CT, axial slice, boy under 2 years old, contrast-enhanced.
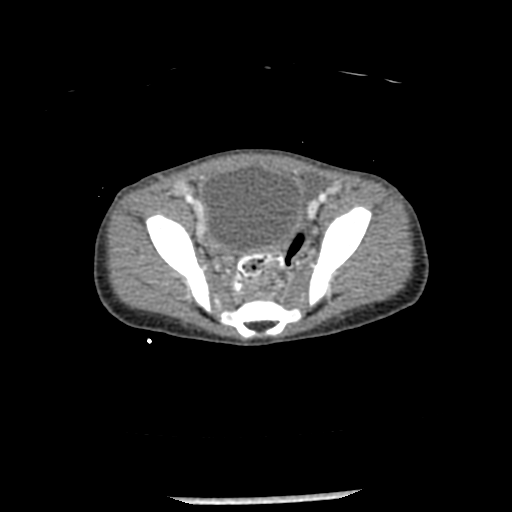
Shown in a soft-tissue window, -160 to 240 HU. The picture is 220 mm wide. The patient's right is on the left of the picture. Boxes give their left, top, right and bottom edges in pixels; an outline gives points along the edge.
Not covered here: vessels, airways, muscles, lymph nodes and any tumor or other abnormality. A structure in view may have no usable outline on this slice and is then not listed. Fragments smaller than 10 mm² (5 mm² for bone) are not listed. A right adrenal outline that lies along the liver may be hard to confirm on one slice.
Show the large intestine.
At left=167, top=181, right=193, bottom=199; outline (302, 222) (307, 229) (310, 242) (306, 253) (298, 265) (291, 270) (269, 270) (260, 274) (248, 285) (243, 301) (240, 304) (236, 304) (232, 299) (231, 280) (237, 258) (240, 255) (268, 252) (280, 247) (291, 237) (295, 229); 5.1 cm².
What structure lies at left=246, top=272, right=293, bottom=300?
Rectum.
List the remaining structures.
Urinary bladder: outline (250, 162) (271, 166) (300, 181) (302, 194) (297, 221) (290, 235) (272, 248) (257, 252) (229, 251) (214, 244) (208, 236) (198, 185) (215, 171); 13.9 cm²
Bones: outline (155, 215) (161, 215) (179, 224) (187, 233) (197, 263) (202, 269) (207, 284) (209, 310) (196, 300) (187, 279) (159, 254) (153, 244) (146, 222); outline (254, 301) (270, 301) (287, 311) (297, 310) (300, 316) (295, 321) (288, 322) (280, 332) (275, 334) (267, 333) (267, 331) (277, 325) (279, 323) (278, 320) (260, 319) (244, 321) (243, 325) (247, 329) (254, 332) (252, 335) (246, 337) (242, 335) (234, 326) (222, 321) (221, 315) (224, 312) (235, 312) (243, 305); outline (355, 207) (362, 207) (370, 213) (365, 232) (354, 251) (331, 274) (324, 294) (311, 304) (309, 301) (310, 281) (325, 233) (336, 218)
Skin surface: outline (242, 148) (292, 152) (372, 174) (388, 182) (413, 209) (425, 242) (427, 277) (417, 298) (395, 313) (358, 327) (267, 345) (232, 345) (188, 339) (140, 329) (113, 315) (102, 302) (94, 279) (96, 238) (112, 201) (127, 186) (151, 174) (210, 154)